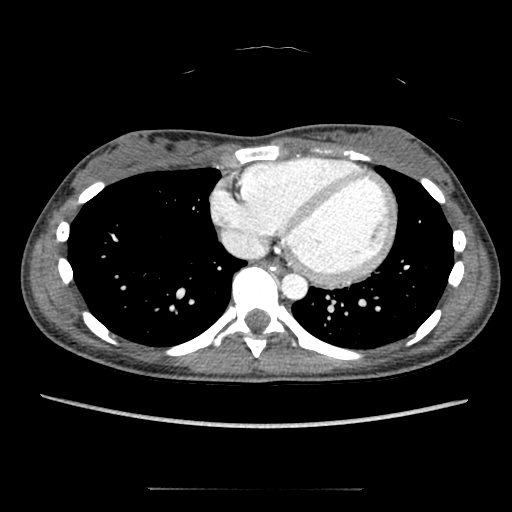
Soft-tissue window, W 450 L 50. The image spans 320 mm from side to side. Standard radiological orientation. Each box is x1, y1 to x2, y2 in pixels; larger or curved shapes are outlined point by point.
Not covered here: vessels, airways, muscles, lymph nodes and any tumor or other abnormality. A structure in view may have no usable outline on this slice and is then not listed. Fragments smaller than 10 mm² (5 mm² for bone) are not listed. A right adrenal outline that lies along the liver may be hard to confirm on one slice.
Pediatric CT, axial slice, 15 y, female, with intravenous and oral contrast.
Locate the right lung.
Outline [196, 164, 210, 165, 220, 171, 221, 177, 210, 196, 211, 217, 225, 248, 246, 264, 233, 277, 227, 308, 203, 332, 162, 349, 132, 345, 114, 335, 78, 299, 73, 287, 72, 268, 65, 254, 70, 222, 80, 206, 122, 176, 148, 169]; area 94.0 cm².
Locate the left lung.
Outline [380, 166, 414, 180, 438, 204, 451, 229, 453, 264, 432, 311, 405, 336, 374, 345, 361, 344, 356, 340, 348, 343, 325, 340, 300, 323, 292, 306, 303, 300, 311, 288, 323, 290, 327, 302, 325, 319, 329, 322, 338, 303, 337, 290, 349, 290, 381, 272, 379, 268, 396, 238, 399, 209, 394, 190, 377, 171] with a hole [401, 259, 410, 264, 408, 270, 401, 268] with a hole [359, 297, 368, 302, 364, 308, 357, 304]; area 48.2 cm².
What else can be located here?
- Right breast: outline [142, 130, 192, 132, 205, 137, 211, 143, 194, 153, 155, 155, 124, 162, 99, 173, 73, 192, 70, 190, 81, 163, 88, 155, 124, 134]; area 13.2 cm²
- Heart: outline [294, 157, 330, 157, 356, 162, 374, 171, 390, 187, 396, 206, 393, 237, 381, 262, 368, 274, 342, 284, 316, 283, 286, 259, 277, 242, 242, 229, 221, 227, 212, 221, 209, 197, 222, 177, 260, 162]; area 66.8 cm²
- Vertebral canal: x1=244 y1=308 x2=270 y2=331
- Esophagus: x1=264 y1=260 x2=285 y2=276; area 1.1 cm²
- Left breast: outline [358, 124, 398, 127, 419, 139, 450, 168, 461, 185, 463, 196, 456, 199, 419, 168, 390, 153, 354, 143, 313, 139, 307, 136, 327, 127]; area 14.0 cm²
- Bone: x1=56 y1=222 x2=69 y2=241; x1=58 y1=259 x2=71 y2=282; outline [97, 182, 100, 182, 103, 185, 102, 188, 88, 200, 80, 202, 78, 199, 81, 193]; outline [85, 313, 90, 314, 106, 328, 107, 333, 112, 340, 111, 342, 101, 338, 88, 327, 84, 320]; outline [251, 267, 261, 268, 275, 280, 277, 302, 303, 329, 327, 344, 356, 353, 358, 357, 338, 359, 307, 349, 300, 345, 297, 336, 285, 324, 281, 331, 267, 333, 265, 330, 270, 317, 259, 308, 250, 310, 244, 318, 249, 330, 247, 333, 240, 331, 228, 333, 218, 344, 211, 342, 183, 355, 171, 355, 169, 350, 202, 334, 235, 305, 234, 279, 242, 270]; x1=236 y1=146 x2=278 y2=163; x1=246 y1=337 x2=265 y2=356; x1=346 y1=151 x2=366 y2=159; outline [436, 311, 439, 311, 440, 313, 439, 319, 436, 324, 423, 337, 410, 343, 415, 337, 420, 326]; outline [423, 179, 429, 180, 439, 189, 444, 198, 443, 201, 438, 201, 430, 194, 422, 184]; x1=449 y1=262 x2=463 y2=285; x1=453 y1=230 x2=465 y2=251
- Body surface (skin): outline [312, 124, 378, 124, 400, 128, 431, 148, 456, 176, 489, 234, 500, 274, 499, 294, 490, 317, 462, 349, 427, 369, 374, 381, 179, 383, 128, 375, 90, 363, 53, 342, 32, 319, 20, 282, 26, 242, 56, 189, 91, 152, 115, 138, 140, 130, 201, 130, 257, 136]